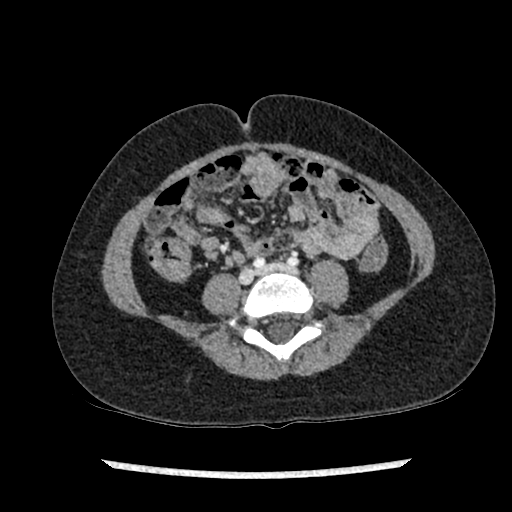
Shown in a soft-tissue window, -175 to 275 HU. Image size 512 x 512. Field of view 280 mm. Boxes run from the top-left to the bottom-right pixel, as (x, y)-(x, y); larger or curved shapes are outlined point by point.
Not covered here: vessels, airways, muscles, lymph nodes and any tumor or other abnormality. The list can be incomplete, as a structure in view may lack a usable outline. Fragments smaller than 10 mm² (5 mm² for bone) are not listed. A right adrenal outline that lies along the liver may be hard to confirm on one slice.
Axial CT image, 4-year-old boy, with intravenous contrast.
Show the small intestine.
Outline (265, 150) (315, 160) (364, 185) (380, 202) (376, 235) (357, 255) (342, 260) (324, 252) (310, 258) (297, 247) (249, 257) (233, 233) (202, 223) (197, 226) (200, 241) (194, 246) (168, 227) (159, 234) (149, 233) (144, 228) (146, 211) (154, 198) (171, 183) (223, 154).
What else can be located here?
- Large intestine: (143, 235)-(192, 283); (358, 235)-(388, 272)
- Bones: (230, 321)-(234, 325); outline (317, 323) (320, 324) (319, 329) (321, 332) (314, 338) (304, 342) (297, 347) (286, 359) (282, 357) (278, 359) (273, 354) (259, 345) (247, 342) (243, 337) (244, 332) (248, 328) (251, 328) (259, 332) (272, 344) (283, 345) (288, 342) (302, 328) (306, 326) (313, 327); (244, 273)-(312, 317)
- Skin surface: outline (280, 94) (328, 102) (368, 121) (428, 172) (463, 211) (483, 246) (494, 286) (493, 324) (479, 361) (460, 385) (434, 403) (356, 419) (242, 427) (184, 427) (133, 417) (102, 403) (84, 389) (69, 369) (58, 345) (52, 318) (52, 292) (58, 264) (90, 189) (119, 149) (154, 121) (197, 104) (216, 104) (245, 111) (262, 98)